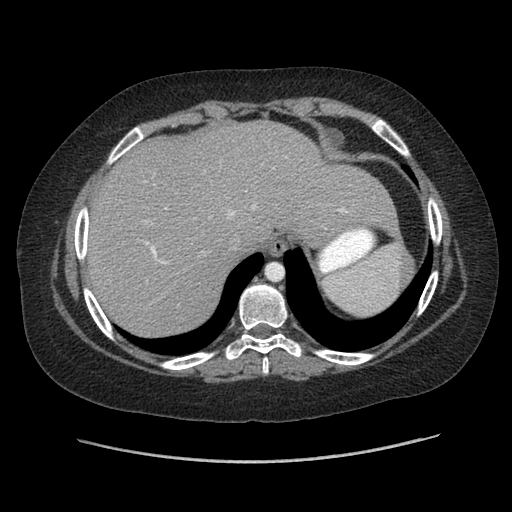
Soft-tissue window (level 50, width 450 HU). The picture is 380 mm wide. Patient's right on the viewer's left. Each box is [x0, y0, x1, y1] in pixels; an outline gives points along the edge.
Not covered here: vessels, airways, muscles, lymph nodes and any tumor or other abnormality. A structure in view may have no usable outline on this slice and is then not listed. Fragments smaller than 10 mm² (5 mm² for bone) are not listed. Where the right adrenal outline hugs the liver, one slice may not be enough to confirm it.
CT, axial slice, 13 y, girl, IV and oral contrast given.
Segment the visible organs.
| Label | Position |
|---|---|
| Liver | outline 258,120 278,122 301,132 316,146 323,160 365,170 385,188 413,265 411,280 408,283 402,281 404,253 400,243 369,221 350,223 320,245 311,245 291,232 278,230 258,251 247,255 229,270 215,309 201,324 187,331 159,337 138,335 122,328 100,303 88,264 92,208 106,176 127,152 146,139 179,136 230,122 |
| Right lung | outline 257,253 263,258 260,269 239,294 235,309 225,326 205,346 189,353 156,353 141,347 127,337 126,334 150,340 169,338 186,334 201,327 216,311 230,273 249,256 |
| Spinal canal | outline 261,323 268,325 270,328 269,335 264,338 260,338 253,333 253,328 |
| Esophagus | outline 278,238 286,239 288,243 288,248 280,255 272,256 269,254 268,248 270,244 |
| Left lung | outline 296,248 307,262 324,308 345,322 367,320 386,311 410,285 428,255 431,267 413,310 390,337 364,349 340,351 313,337 290,308 286,297 284,254 |
| Stomach | outline 362,225 367,226 373,231 375,237 373,247 351,265 329,274 321,274 316,267 316,256 320,250 340,233 355,226 |
| Spleen | outline 393,243 397,243 401,249 398,269 399,288 395,298 386,307 371,315 356,315 337,306 323,289 322,280 326,276 352,266 379,248 |
| Skeleton | outline 83,209 86,210 88,216 88,231 86,252 84,256 80,258 76,253 74,234 77,217; outline 86,289 96,299 101,310 109,322 111,337 101,330 90,313 84,296 84,291; outline 135,128 139,129 143,136 142,138 110,162 110,156 118,143; outline 201,352 212,355 201,363 179,370 164,367 162,365 165,362 168,362 176,358; outline 244,334 247,334 258,339 267,339 277,334 281,334 285,338 298,345 300,354 296,356 283,347 278,346 272,348 265,353 251,347 247,347 236,357 229,359 226,356 227,348; outline 258,285 265,285 273,288 280,294 283,300 285,319 277,327 260,321 247,329 242,322 240,317 240,301 242,295 248,288; [263, 358, 267, 372]; outline 323,350 330,350 334,352 343,353 368,354 371,355 371,357 361,363 353,365 340,364 334,361 330,361 316,353; outline 378,120 381,120 388,126 402,141 407,150 406,155 386,141 373,129 373,125; outline 434,272 437,273 437,281 433,293 426,306 419,314 418,312 420,298 430,276; outline 430,200 432,200 435,203 441,216 441,236 439,241 432,238 430,231 428,218 428,203 |
| Outer skin contour | outline 295,66 356,70 396,84 434,116 471,167 493,221 498,274 489,321 469,359 450,379 424,393 296,421 218,423 134,413 96,405 61,387 40,366 26,338 16,258 24,205 50,157 96,109 139,82 200,70 261,70 |